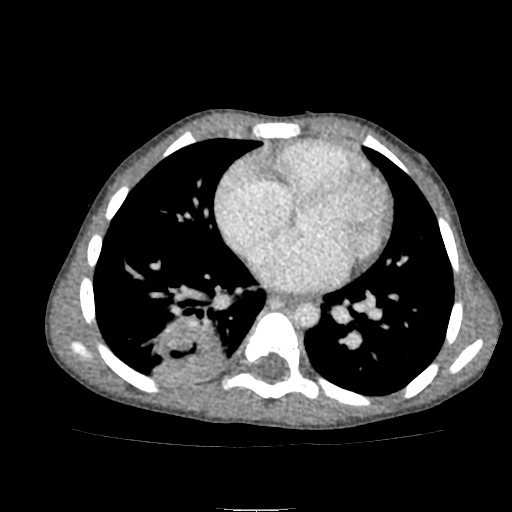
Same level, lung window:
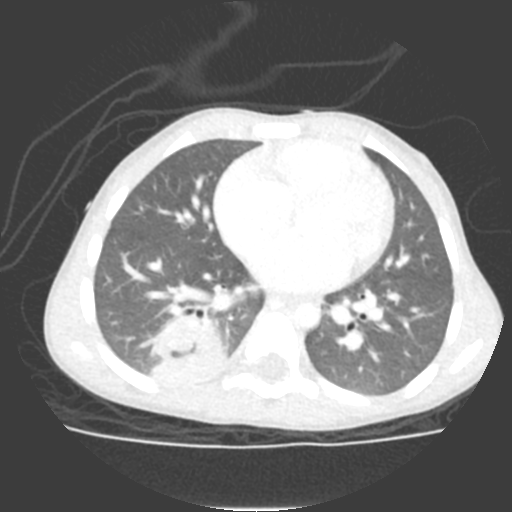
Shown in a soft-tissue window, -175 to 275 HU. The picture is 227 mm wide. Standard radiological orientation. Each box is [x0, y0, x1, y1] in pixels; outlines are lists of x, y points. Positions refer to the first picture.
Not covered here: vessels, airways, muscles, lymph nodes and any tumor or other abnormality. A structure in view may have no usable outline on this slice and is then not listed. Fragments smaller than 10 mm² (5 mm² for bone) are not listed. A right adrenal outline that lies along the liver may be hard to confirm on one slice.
Pediatric CT, axial slice, boy, 4 years old, contrast-enhanced.
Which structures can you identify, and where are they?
The spinal canal is at [256, 355, 285, 382]. Right lung at outline 208,138 249,139 261,143 235,160 224,172 215,190 213,212 224,242 264,290 265,303 230,356 224,353 212,322 205,314 201,317 194,313 185,314 174,305 171,311 175,317 159,335 154,348 161,361 146,375 117,357 100,333 94,304 94,269 110,221 130,190 159,161 185,146 with a hole 183,285 201,292 205,298 175,299 170,290 with a hole 218,286 232,297 232,302 222,310 215,310 209,305; about 47.5 cm² on this slice. Left lung: outline 365,148 384,156 415,183 435,215 453,274 453,304 437,354 406,385 386,395 365,395 329,381 312,366 304,344 306,331 320,321 324,296 361,276 380,257 392,233 394,198 380,169 366,156 with a hole 367,289 375,295 377,305 382,308 381,320 375,322 363,313 352,311 354,319 344,326 328,314 331,306 345,297 352,303 363,299 with a hole 352,329 357,329 363,340 355,350 337,342; about 34.8 cm² on this slice. The heart is at outline 292,139 326,141 356,152 377,170 391,196 391,226 378,255 356,276 326,290 290,290 266,282 226,241 216,218 216,193 230,166 259,147; about 41.7 cm² on this slice. The esophagus is at [288, 294, 317, 303]. Skeleton at [72, 342, 89, 356]; [79, 278, 94, 322]; [87, 235, 101, 265]; outline 100,344 128,367 151,379 157,390 152,392 145,391 136,387 118,375 104,361 101,356 98,349 98,346; [106, 187, 127, 219]; [164, 132, 194, 155]; outline 272,312 284,315 291,323 298,341 298,372 303,378 317,386 318,393 314,398 295,391 285,393 277,398 262,397 246,387 237,385 224,387 225,381 242,373 249,374 270,385 282,382 290,376 287,361 275,351 269,351 252,362 248,360 245,353 249,338 255,331 258,322 266,314; [254, 125, 299, 138]; outline 320,379 325,380 339,388 360,395 365,398 369,403 367,405 351,405 342,403 326,395 319,382; outline 369,135 389,150 403,164 407,170 406,171 401,168 378,150 365,145 364,142; [405, 364, 437, 397]; [439, 218, 458, 270]; [447, 303, 462, 343]; [450, 339, 482, 373]. Outer skin contour at outline 215,109 278,116 308,112 348,114 379,126 427,161 449,194 469,254 499,312 499,328 492,351 482,371 469,386 432,407 413,413 348,428 301,430 201,421 135,407 92,391 59,365 46,338 48,300 94,199 115,170 156,135 188,116.